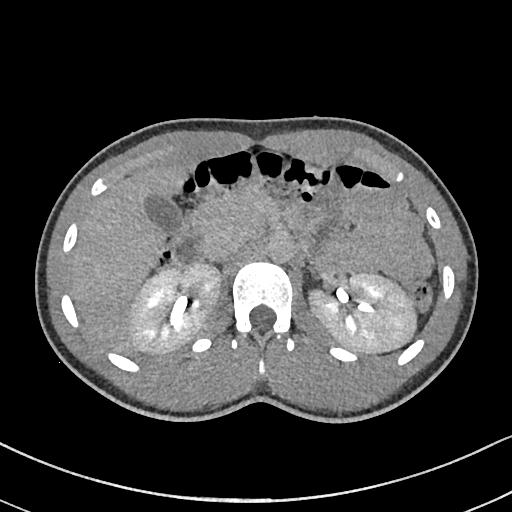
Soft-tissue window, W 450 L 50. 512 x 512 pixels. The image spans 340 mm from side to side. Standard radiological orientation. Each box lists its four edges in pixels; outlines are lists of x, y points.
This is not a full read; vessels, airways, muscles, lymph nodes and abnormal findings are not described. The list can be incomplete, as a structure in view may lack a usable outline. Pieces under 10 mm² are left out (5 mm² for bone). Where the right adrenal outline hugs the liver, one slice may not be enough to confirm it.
Transverse CT slice, 15 y, male, with contrast.
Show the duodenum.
At left=174, top=232, right=204, bottom=263; about 3.4 cm² on this slice.
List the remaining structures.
Spinal canal: left=251, top=306, right=274, bottom=330
Liver: outline (182, 163) (192, 163) (192, 166) (172, 196) (149, 192) (139, 201) (144, 219) (163, 232) (165, 239) (129, 303) (127, 332) (136, 353) (117, 353) (86, 332) (72, 301) (72, 258) (82, 224) (94, 203) (115, 184) (152, 168); about 51.0 cm² on this slice
Gallbladder: left=141, top=194, right=182, bottom=233; about 5.0 cm² on this slice
Pancreas: left=193, top=200, right=265, bottom=239; about 9.7 cm² on this slice
Small intestine: outline (253, 178) (312, 189) (327, 188) (335, 182) (347, 191) (360, 187) (400, 192) (408, 209) (423, 222) (422, 235) (433, 256) (431, 273) (425, 278) (415, 279) (407, 287) (380, 270) (345, 270) (319, 261) (299, 237) (271, 227) (255, 207) (223, 198) (224, 192) (233, 191) (240, 183); about 55.2 cm² on this slice
Large intestine: outline (169, 234) (174, 235) (176, 237) (172, 249) (172, 255) (177, 263) (156, 270) (156, 262); outline (241, 150) (255, 153) (272, 150) (288, 160) (295, 156) (324, 168) (342, 163) (353, 164) (380, 174) (388, 180) (391, 187) (376, 189) (357, 185) (346, 189) (335, 179) (326, 186) (309, 187) (256, 176) (240, 181) (232, 189) (211, 183) (193, 193) (182, 191) (182, 182) (197, 162) (209, 156); left=409, top=281, right=433, bottom=312; about 27.7 cm² on this slice
Right kidney: outline (198, 262) (214, 266) (220, 276) (219, 297) (210, 317) (189, 341) (171, 353) (152, 355) (137, 349) (130, 336) (129, 313) (141, 286) (162, 270); about 27.9 cm² on this slice
Left kidney: outline (361, 273) (390, 279) (401, 288) (413, 305) (416, 328) (412, 338) (404, 345) (376, 354) (355, 352) (341, 345) (314, 315) (308, 302) (308, 295) (313, 289) (326, 292) (345, 306) (374, 312) (350, 284) (350, 278); about 25.3 cm² on this slice
Skeleton: outline (65, 295) (69, 297) (74, 308) (78, 323) (75, 327) (68, 321) (61, 307) (62, 298); left=63, top=224, right=77, bottom=252; left=91, top=179, right=106, bottom=195; outline (110, 353) (115, 353) (127, 358) (133, 362) (138, 367) (138, 369) (136, 371) (123, 370) (111, 362) (108, 357) (108, 354); left=192, top=339, right=211, bottom=352; outline (254, 262) (276, 265) (285, 272) (289, 279) (292, 287) (291, 315) (289, 327) (285, 332) (274, 331) (276, 313) (264, 303) (260, 303) (250, 310) (248, 317) (251, 328) (249, 331) (241, 332) (236, 327) (233, 283) (238, 272) (245, 265); left=259, top=361, right=264, bottom=372; left=287, top=339, right=294, bottom=350; left=330, top=347, right=356, bottom=362; outline (418, 340) (423, 341) (422, 348) (409, 361) (400, 365) (398, 363) (398, 358) (406, 349); left=426, top=207, right=440, bottom=228; left=443, top=266, right=454, bottom=298
Outer skin contour: outline (302, 116) (356, 120) (391, 134) (429, 165) (461, 210) (477, 255) (477, 295) (465, 337) (441, 372) (393, 409) (346, 423) (307, 419) (267, 403) (253, 403) (210, 419) (169, 421) (127, 409) (78, 377) (50, 345) (40, 323) (34, 289) (36, 258) (44, 227) (56, 200) (73, 176) (109, 144) (159, 122) (180, 118) (267, 120)